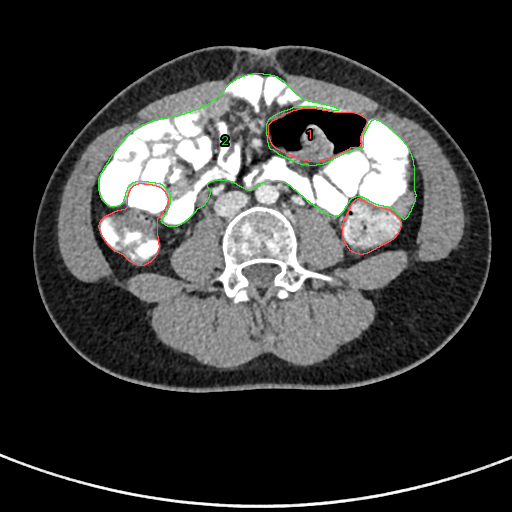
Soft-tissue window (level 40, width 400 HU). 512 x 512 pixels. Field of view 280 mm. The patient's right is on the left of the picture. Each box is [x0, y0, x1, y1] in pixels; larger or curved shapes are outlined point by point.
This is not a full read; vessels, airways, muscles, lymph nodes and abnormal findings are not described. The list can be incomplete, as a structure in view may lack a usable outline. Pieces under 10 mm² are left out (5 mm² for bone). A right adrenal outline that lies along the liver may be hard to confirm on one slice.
CT, axial slice, 13-year-old boy, with contrast.
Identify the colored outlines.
1: large intestine
2: small intestine
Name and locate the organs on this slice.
Small intestine: outline 252,73 277,76 302,98 339,109 298,106 268,120 266,134 269,147 293,161 322,164 361,148 363,134 373,119 392,129 407,145 413,159 416,196 408,216 403,219 390,207 356,196 338,216 333,217 282,181 266,181 251,190 228,180 211,181 207,184 210,194 205,204 177,226 167,226 160,220 169,206 170,195 159,183 133,182 127,188 123,202 117,206 109,206 101,199 98,190 100,173 131,131 152,120 199,108 213,100 236,78. The large intestine is at outline 138,183 159,186 168,197 167,205 157,219 159,244 157,254 144,265 137,265 114,251 106,243 98,227 104,216 127,206 128,192 133,185; outline 308,107 334,112 355,112 365,117 367,123 360,137 360,146 351,147 320,161 299,159 275,148 268,137 268,124 287,112; [342, 198, 401, 254]. The bones are at outline 255,207 279,212 293,231 298,264 307,271 330,279 308,276 296,290 287,289 287,295 282,298 278,294 285,288 274,283 281,267 277,263 259,261 241,269 248,284 240,289 245,291 247,298 236,302 234,296 227,295 224,284 219,279 226,266 224,236 235,217. Skin surface at outline 210,46 250,46 256,49 311,46 346,56 372,68 408,92 437,119 463,151 481,185 489,212 489,270 477,304 467,320 428,359 388,379 345,389 249,388 190,393 157,389 115,377 89,363 60,334 40,296 32,252 38,208 58,161 88,121 121,90 173,58.